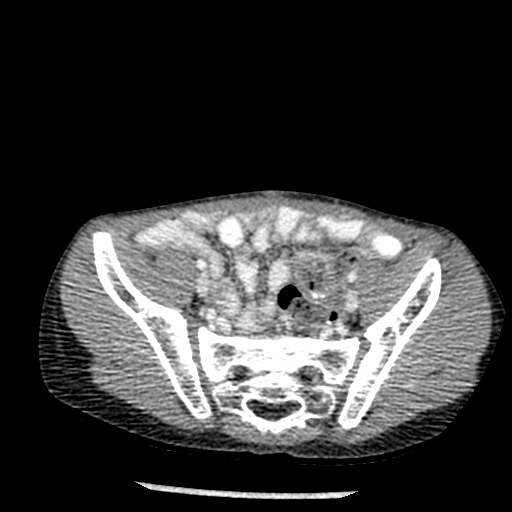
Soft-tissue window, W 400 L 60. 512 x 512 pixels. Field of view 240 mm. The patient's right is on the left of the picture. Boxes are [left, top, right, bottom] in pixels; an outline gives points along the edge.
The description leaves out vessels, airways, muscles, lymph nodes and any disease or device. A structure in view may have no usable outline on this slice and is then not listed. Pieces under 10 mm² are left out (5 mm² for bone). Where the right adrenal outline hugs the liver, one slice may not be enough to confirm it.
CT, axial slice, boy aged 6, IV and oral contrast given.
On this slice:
[{"structure": "small bowel", "location": ["outline 275,204 316,210 341,219 366,218 379,224 381,229 369,238 368,245 376,254 373,258 353,244 306,242 268,250 260,259 255,275 255,290 260,298 267,286 270,266 276,258 288,258 291,270 271,294 275,320 256,333 235,332 229,318 215,305 209,263 204,256 172,247 150,248 132,237 184,208 239,214"]},
{"structure": "large bowel", "location": ["outline 328,246 359,249 365,259 360,266 346,274 344,315 339,326 324,334 301,331 278,310 274,294 292,276 294,262 288,253 290,250", "outline 379,233 392,234 406,248 403,251 391,257 384,257 371,244 371,241 374,236"]},
{"structure": "bone", "location": ["outline 96,232 107,232 111,236 120,266 144,296 180,311 186,321 191,358 196,364 200,387 209,406 210,414 207,417 196,417 173,390 170,379 141,328 105,291 94,262 92,240", "outline 201,327 219,336 258,339 290,336 338,341 355,337 359,345 353,365 340,384 326,382 323,372 313,365 303,365 287,374 303,387 336,388 332,390 335,402 328,415 322,419 307,418 304,427 293,425 277,433 269,429 262,432 250,422 243,421 239,414 220,410 216,405 212,394 214,386 248,381 252,378 252,371 246,365 234,364 227,370 230,374 227,373 220,381 211,381 200,361 197,336 with a hole 249,399 273,403 293,400 298,401 301,407 284,418 271,421 256,416 245,403", "outline 428,257 436,259 440,265 438,299 398,354 395,365 388,372 389,377 380,385 358,423 344,428 338,419 353,381 350,379 357,373 371,345 364,333 398,302"]},
{"structure": "body surface (skin)", "location": ["outline 262,189 334,196 435,224 458,237 483,267 501,301 499,331 470,394 434,436 398,451 355,459 304,459 199,450 161,443 124,431 64,404 50,392 41,374 38,354 42,304 56,264 85,223 110,212"]}]